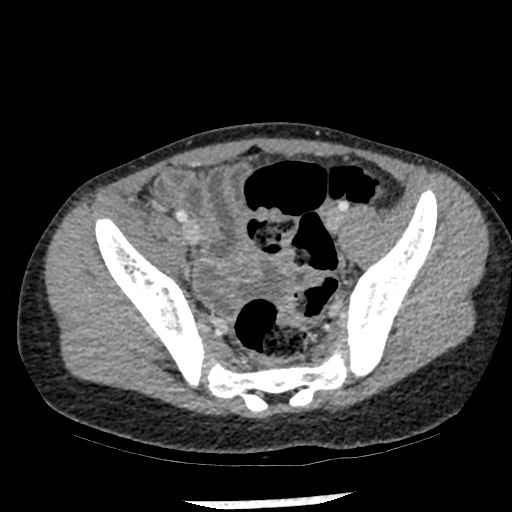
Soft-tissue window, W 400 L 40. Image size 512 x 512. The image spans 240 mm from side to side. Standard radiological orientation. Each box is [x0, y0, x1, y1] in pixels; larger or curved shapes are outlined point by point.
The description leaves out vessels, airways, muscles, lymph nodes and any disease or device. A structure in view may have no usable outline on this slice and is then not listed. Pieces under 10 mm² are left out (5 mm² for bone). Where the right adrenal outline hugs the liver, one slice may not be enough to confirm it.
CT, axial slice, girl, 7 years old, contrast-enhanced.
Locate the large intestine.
Outline 286,158 323,163 359,162 385,179 388,188 372,204 354,204 338,199 325,203 320,216 343,261 340,291 325,311 322,321 309,331 309,346 301,359 265,364 250,358 236,345 232,335 234,318 240,306 254,296 286,301 300,279 300,273 292,263 291,250 268,255 255,249 247,239 242,184 254,168.
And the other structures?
Small intestine: outline 239,160 252,163 240,182 242,229 246,241 255,251 269,257 291,252 290,264 298,276 287,298 280,300 264,293 249,296 238,305 231,320 227,320 205,305 192,288 194,261 202,242 200,225 189,211 160,203 151,188 157,174 168,166 202,169
Bones: outline 100,219 110,220 146,261 182,291 203,349 197,384 191,384 185,378 160,337 111,275 95,233 96,222; outline 336,353 340,354 346,368 344,380 335,388 315,390 311,400 304,405 292,405 290,400 298,392 309,387 305,383 279,392 254,387 244,389 242,392 244,394 255,395 267,405 259,411 251,410 238,393 231,397 220,397 215,395 209,387 208,375 216,364 238,374 297,367 314,368 322,365; outline 428,190 436,201 436,224 430,248 393,317 379,361 367,373 357,375 350,368 347,328 350,297 359,279 400,240 421,195
Skin surface: outline 270,120 327,126 437,160 472,183 510,228 510,301 487,362 464,402 443,423 400,441 349,450 293,448 243,455 201,454 153,447 87,427 57,411 39,390 20,352 17,307 30,255 58,208 92,177 168,143 231,124